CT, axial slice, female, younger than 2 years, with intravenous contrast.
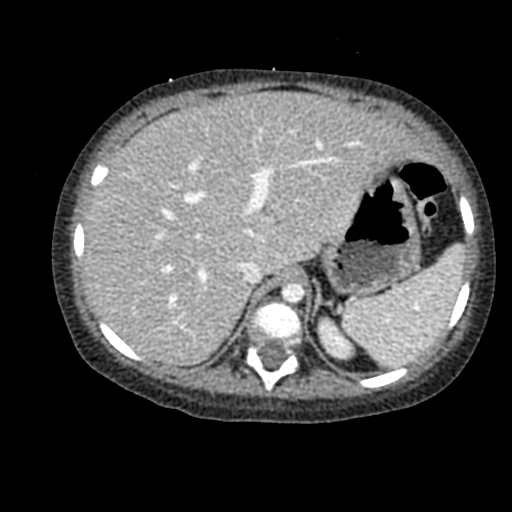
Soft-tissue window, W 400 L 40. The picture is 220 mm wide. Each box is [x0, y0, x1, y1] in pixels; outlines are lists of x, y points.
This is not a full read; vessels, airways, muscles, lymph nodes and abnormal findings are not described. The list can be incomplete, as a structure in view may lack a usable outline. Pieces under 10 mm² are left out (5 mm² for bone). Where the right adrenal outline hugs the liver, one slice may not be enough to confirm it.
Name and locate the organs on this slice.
The vertebral canal is at [259, 340, 285, 368]. Liver at outline 263,92 310,94 353,107 408,132 426,147 433,158 406,154 373,167 357,186 332,235 311,255 260,277 247,294 233,325 208,356 190,364 173,364 150,357 132,346 110,325 90,294 85,263 85,228 90,206 118,155 152,123 187,108. The spleen is at outline 457,242 465,245 464,258 457,291 443,327 410,360 394,368 382,366 342,327 344,310 353,302 399,287 434,265 445,250. Stomach at outline 385,169 389,169 402,185 411,204 420,244 419,265 407,275 374,291 337,291 324,270 322,252 330,244 363,182 373,173. Large bowel: outline 418,159 437,166 443,172 448,183 447,191 434,199 439,207 439,212 438,216 431,220 431,234 426,238 421,236 414,203 407,188 395,173 395,168 400,164. Left adrenal at outline 311,275 318,280 321,287 323,299 325,301 334,302 333,307 335,311 335,314 332,315 331,310 328,306 320,305 314,316 312,324 310,321 310,315 315,300 315,286 308,280 308,277. Left kidney: outline 320,316 328,316 335,321 337,328 354,346 356,352 353,357 348,359 337,358 329,353 321,345 318,338 317,329 318,318. Bone at [74, 225, 84, 255]; [91, 166, 107, 185]; outline 101,324 105,324 133,351 139,359 130,357 117,349 103,333; outline 251,348 255,350 261,363 261,367 266,372 271,373 277,371 283,363 291,356 295,358 296,366 292,372 280,376 268,389 261,375 252,365 248,363 248,351; [256, 304, 299, 337]; [361, 368, 405, 387]; [449, 284, 468, 326]; [460, 198, 473, 233]. The body surface (skin) is at outline 224,68 325,72 389,84 432,108 464,145 480,176 491,213 495,285 489,315 472,355 459,374 435,395 396,411 336,422 217,421 195,417 144,399 101,375 78,352 60,311 51,266 54,217 72,164 99,126 137,93 179,76.